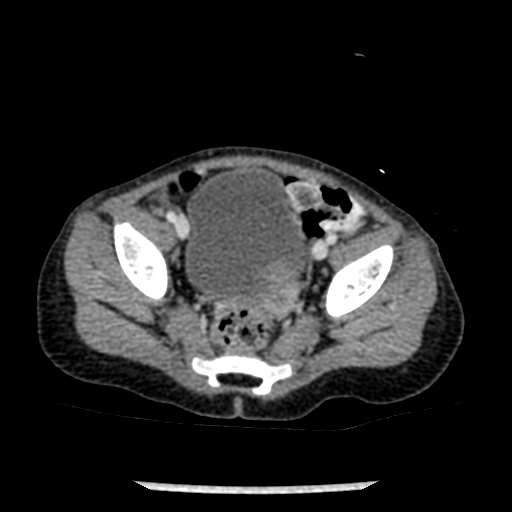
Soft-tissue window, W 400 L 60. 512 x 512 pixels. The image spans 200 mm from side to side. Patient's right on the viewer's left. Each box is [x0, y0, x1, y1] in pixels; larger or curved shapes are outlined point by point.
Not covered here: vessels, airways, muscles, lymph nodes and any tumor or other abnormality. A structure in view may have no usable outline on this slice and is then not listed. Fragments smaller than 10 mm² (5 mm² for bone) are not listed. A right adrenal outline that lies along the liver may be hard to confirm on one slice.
Transverse CT slice, boy, younger than 2 years, with intravenous and oral contrast.
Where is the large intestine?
At [160, 170, 203, 199]; outline 277,261 285,261 290,265 293,279 300,284 300,294 295,305 288,313 275,318 262,304 253,298 266,296 271,292 272,290 266,276 266,268 269,264; outline 287,174 343,187 367,212 369,218 366,224 348,237 328,232 311,243 306,242 302,228 286,196 284,176; 9.5 cm².
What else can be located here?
- Urinary bladder: outline 244,168 266,170 281,179 285,199 303,240 304,263 295,278 294,267 288,259 269,261 262,272 268,293 225,297 204,291 188,276 186,250 192,236 188,203 209,179; 18.0 cm²
- Rectum: outline 234,299 246,300 257,304 269,318 270,330 267,343 258,351 251,353 228,351 214,343 211,338 214,305 221,300; 4.2 cm²
- Bones: outline 125,222 150,241 164,260 167,284 163,295 158,299 151,298 137,288 120,265 115,247 114,228 117,224; outline 224,356 244,356 255,358 273,367 288,364 291,373 286,377 277,379 271,385 270,390 267,393 257,394 253,389 259,387 263,382 263,379 259,376 239,371 219,372 215,374 215,379 218,385 213,386 208,382 209,377 207,375 197,372 192,366 194,358 203,361 211,361; outline 384,245 388,245 392,249 392,260 389,270 378,289 361,305 351,311 340,316 331,315 326,307 326,296 334,276 348,264
- Skin surface: outline 221,146 272,148 325,162 388,198 424,228 441,254 463,314 463,332 457,351 431,386 409,399 390,404 333,401 292,421 223,420 201,417 116,388 81,381 51,362 37,335 36,292 46,254 68,216 97,192 189,154